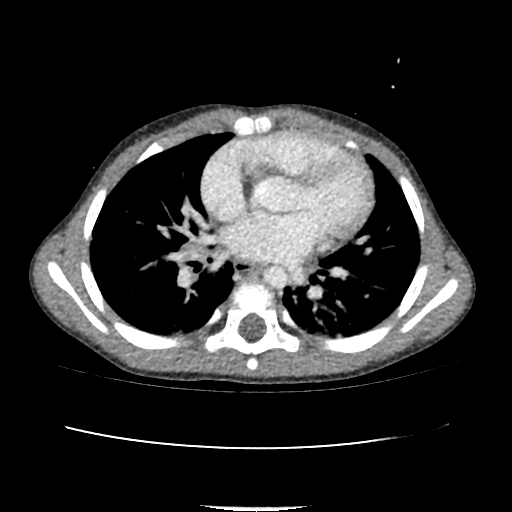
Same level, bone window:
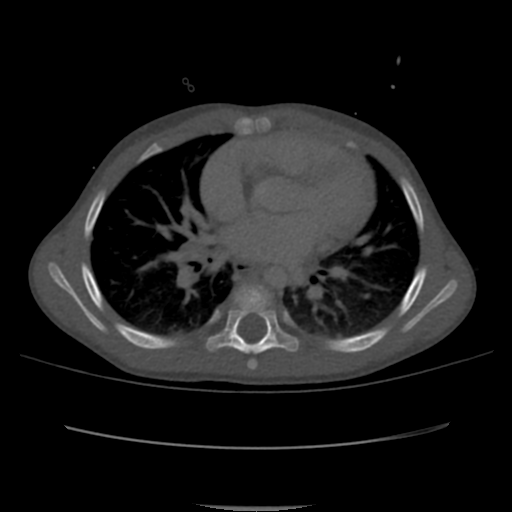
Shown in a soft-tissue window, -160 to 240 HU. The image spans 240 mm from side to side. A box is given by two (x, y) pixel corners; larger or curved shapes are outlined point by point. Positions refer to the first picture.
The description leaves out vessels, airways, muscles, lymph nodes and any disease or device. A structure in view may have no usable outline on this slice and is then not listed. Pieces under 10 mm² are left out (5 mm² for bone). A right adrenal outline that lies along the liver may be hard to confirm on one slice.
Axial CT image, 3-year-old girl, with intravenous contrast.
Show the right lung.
Outline (217, 134) (227, 134) (229, 138) (208, 155) (201, 168) (199, 201) (202, 211) (190, 198) (183, 169) (183, 194) (179, 206) (181, 220) (178, 223) (162, 197) (152, 190) (170, 223) (156, 221) (151, 227) (167, 240) (172, 239) (172, 232) (185, 240) (176, 249) (159, 253) (135, 271) (141, 274) (157, 268) (161, 262) (173, 263) (177, 269) (175, 287) (183, 291) (182, 308) (192, 298) (200, 296) (197, 284) (202, 276) (210, 276) (211, 282) (227, 266) (231, 269) (231, 288) (202, 323) (191, 318) (186, 327) (175, 323) (163, 327) (159, 318) (149, 327) (131, 323) (108, 302) (92, 268) (92, 233) (102, 207) (124, 177) (145, 160) (195, 138) with a hole (126, 209) (134, 217) (150, 224) (134, 224) (124, 211).
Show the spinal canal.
Outline (250, 314) (255, 314) (259, 316) (264, 323) (264, 330) (262, 334) (256, 338) (247, 337) (242, 332) (242, 321) (246, 316).
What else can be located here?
Heart: outline (279, 131) (313, 134) (349, 149) (366, 165) (373, 184) (371, 209) (355, 234) (323, 255) (296, 263) (266, 263) (236, 253) (218, 231) (201, 195) (204, 168) (219, 148) (235, 139)
Esophagus: (234, 262)-(259, 271)
Left lung: outline (374, 162) (379, 163) (399, 187) (415, 223) (419, 241) (419, 256) (411, 280) (399, 302) (386, 314) (373, 307) (372, 313) (367, 313) (362, 302) (372, 297) (371, 289) (388, 292) (390, 287) (372, 283) (352, 271) (355, 266) (361, 265) (356, 260) (347, 265) (338, 259) (329, 261) (332, 255) (346, 247) (361, 247) (360, 255) (367, 258) (374, 252) (398, 246) (389, 243) (377, 247) (369, 243) (373, 231) (361, 232) (378, 201); (349, 279)-(364, 291)
Skeleton: outline (51, 262) (57, 265) (82, 303) (106, 328) (105, 331) (102, 331) (97, 328) (88, 319) (76, 301) (54, 281) (48, 270) (48, 265); outline (83, 263) (88, 267) (91, 272) (97, 288) (99, 290) (102, 299) (102, 309) (99, 309) (96, 306) (86, 289) (82, 278) (81, 270); outline (101, 190) (105, 192) (103, 202) (89, 235) (86, 237) (84, 235) (84, 223) (86, 216) (92, 201); outline (116, 323) (123, 324) (154, 336) (173, 340) (175, 341) (175, 344) (170, 347) (157, 349) (147, 349) (139, 347) (127, 340) (117, 330) (115, 327); (140, 143)-(161, 160); outline (244, 285) (259, 285) (266, 290) (269, 294) (269, 304) (266, 308) (275, 312) (280, 329) (298, 341) (297, 348) (294, 351) (273, 347) (258, 353) (245, 353) (227, 346) (212, 351) (206, 347) (208, 338) (218, 334) (226, 326) (228, 312) (239, 307) (235, 301) (235, 295) with a hole (251, 311) (260, 315) (266, 323) (265, 334) (259, 341) (252, 344) (246, 342) (237, 332) (240, 320); (235, 117)-(270, 134); outline (381, 328) (388, 329) (385, 335) (376, 343) (361, 351) (336, 351) (327, 346) (327, 342) (330, 340) (350, 338); outline (422, 267) (426, 268) (426, 274) (421, 289) (408, 310) (402, 315) (399, 315) (402, 300) (417, 272); outline (402, 178) (406, 179) (411, 185) (419, 201) (423, 214) (422, 229) (416, 221) (402, 188); outline (450, 280) (455, 280) (457, 283) (457, 286) (453, 293) (444, 301) (427, 312) (410, 329) (403, 331) (402, 328) (404, 325) (415, 316)
Outer skin contour: outline (206, 104) (316, 106) (359, 120) (394, 143) (415, 169) (439, 217) (471, 268) (473, 298) (459, 323) (427, 348) (373, 373) (341, 381) (299, 385) (182, 382) (142, 377) (113, 365) (59, 327) (44, 312) (32, 290) (30, 267) (38, 247) (72, 208) (99, 166) (122, 140) (154, 120)